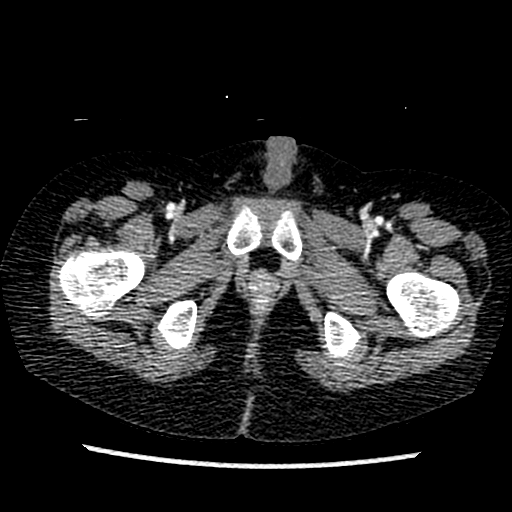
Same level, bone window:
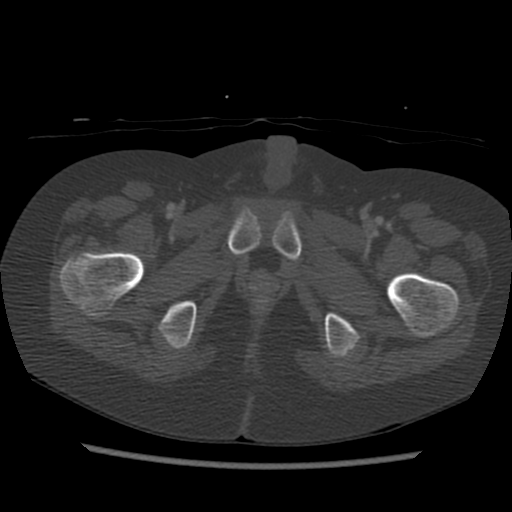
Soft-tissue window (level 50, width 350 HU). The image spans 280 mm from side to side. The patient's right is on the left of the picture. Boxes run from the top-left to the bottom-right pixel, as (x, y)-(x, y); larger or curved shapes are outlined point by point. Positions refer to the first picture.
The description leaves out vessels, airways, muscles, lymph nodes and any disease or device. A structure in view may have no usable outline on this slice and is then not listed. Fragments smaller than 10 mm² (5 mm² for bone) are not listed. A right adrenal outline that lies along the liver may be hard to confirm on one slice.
Axial CT image, boy, 10 years old, contrast-enhanced.
Anatomy:
- Right proximal femur: outline (78, 252) (93, 254) (127, 252) (135, 255) (142, 263) (143, 274) (139, 282) (122, 295) (103, 317) (94, 318) (81, 313) (66, 297) (60, 284) (60, 270) (66, 261); about 12.3 cm² on this slice
- Prostate: (248, 270)-(274, 295); about 1.7 cm² on this slice
- Rectum: (253, 298)-(268, 320)
- Left proximal femur: outline (405, 273) (417, 273) (448, 284) (457, 294) (458, 306) (455, 317) (441, 332) (427, 337) (417, 336) (411, 332) (388, 298) (387, 288) (391, 280) (395, 276); about 10.0 cm² on this slice
- Other bones: (158, 300)-(196, 348); (227, 208)-(261, 254); (272, 212)-(301, 259); (323, 312)-(359, 356)
- Outer skin contour: outline (271, 136) (295, 139) (367, 170) (403, 168) (451, 176) (480, 188) (509, 214) (510, 299) (489, 359) (466, 397) (420, 419) (344, 441) (296, 446) (263, 445) (245, 440) (215, 443) (165, 437) (118, 422) (58, 393) (29, 370) (16, 344) (1, 298) (1, 250) (28, 203) (51, 178) (77, 162) (111, 152) (150, 150) (195, 156)